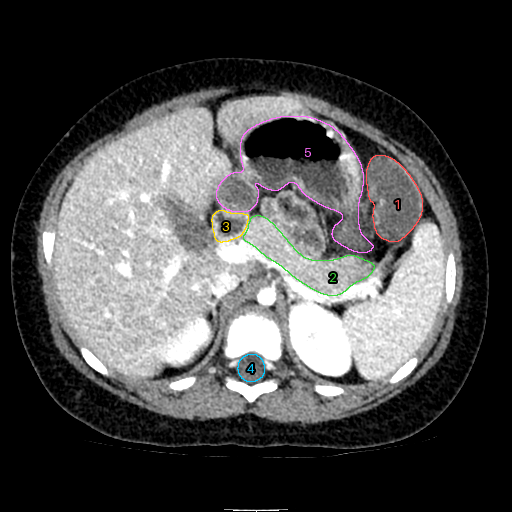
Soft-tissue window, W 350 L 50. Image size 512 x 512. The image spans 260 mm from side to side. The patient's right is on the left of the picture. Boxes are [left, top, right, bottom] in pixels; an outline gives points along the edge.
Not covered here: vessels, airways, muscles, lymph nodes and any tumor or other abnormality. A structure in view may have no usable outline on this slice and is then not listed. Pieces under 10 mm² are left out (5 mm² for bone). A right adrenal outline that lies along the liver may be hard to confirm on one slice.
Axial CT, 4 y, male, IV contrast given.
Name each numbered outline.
1: large intestine
2: pancreas
3: duodenum
4: spinal canal
5: stomach
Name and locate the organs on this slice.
- Spinal canal: outline 247,354 256,354 262,359 264,364 264,373 262,377 255,381 246,381 241,378 238,373 238,362 243,356
- Liver: outline 198,107 210,112 211,142 227,155 231,169 218,182 205,215 172,193 162,196 161,211 175,242 188,254 200,255 211,250 225,262 251,262 256,269 248,277 234,272 216,275 210,282 209,301 201,313 157,343 155,353 163,366 160,372 149,377 133,377 100,358 78,335 62,307 55,276 59,216 74,179 101,150 154,120; outline 256,96 277,96 297,100 305,106 311,115 281,114 262,119 247,127 242,132 237,145 233,147 225,141 218,130 218,111 225,102
- Gallbladder: outline 168,195 180,198 189,204 206,223 210,233 210,242 205,251 200,253 187,251 174,237 162,208 162,200
- Spleen: outline 424,219 436,225 443,250 443,288 437,313 424,339 406,361 382,377 367,379 354,362 343,315 349,308 381,295 388,288 400,263 411,250 416,226
- Stomach: outline 280,116 307,116 320,120 337,130 352,148 363,172 358,223 361,233 373,245 371,250 357,252 335,241 332,229 342,215 306,196 293,182 278,190 256,183 257,202 248,211 231,211 218,202 216,190 220,182 230,173 243,169 240,156 243,134 256,124
- Pancreas: outline 255,215 263,216 272,222 306,258 332,260 354,255 371,262 374,268 367,277 357,281 340,294 320,293 296,279 243,239 250,218
- Duodenum: outline 218,210 224,210 231,213 243,213 248,215 246,227 240,236 222,242 217,241 215,239 211,219 212,215
- Small intestine: outline 282,190 291,191 314,208 325,239 325,250 319,257 311,258 303,254 279,227 260,211 259,205 263,197 272,197
- Large intestine: outline 375,155 385,155 398,162 410,175 421,194 421,215 413,228 398,241 381,238 374,228 372,217 374,205 368,196 366,169 370,159
- Right adrenal gland: [204, 299, 217, 346]
- Left adrenal gland: [285, 285, 302, 305]
- Right kidney: outline 198,317 204,318 209,323 211,329 204,346 188,363 178,366 164,363 157,353 157,347 160,342 191,320
- Left kidney: outline 298,302 315,303 340,319 350,350 350,365 344,373 334,376 317,372 307,366 295,351 289,332 289,313 291,307
- Bones: [43, 232, 54, 259]; [82, 349, 106, 372]; [171, 378, 193, 389]; outline 248,314 266,318 272,321 277,327 280,336 280,353 277,358 268,359 256,351 248,351 236,357 230,357 226,353 230,327 237,318; outline 230,380 242,382 250,386 263,382 272,382 276,386 272,391 262,393 250,401 239,392 228,387 227,383; [316, 386, 341, 395]; [392, 359, 416, 381]; [446, 256, 455, 299]
- Skin surface: outline 218,57 303,62 367,82 397,98 416,113 435,134 461,176 479,216 487,251 485,327 477,355 460,390 445,410 416,434 363,451 296,447 159,447 125,442 99,433 65,411 52,398 34,370 16,322 10,272 14,221 32,176 68,129 116,88 165,66